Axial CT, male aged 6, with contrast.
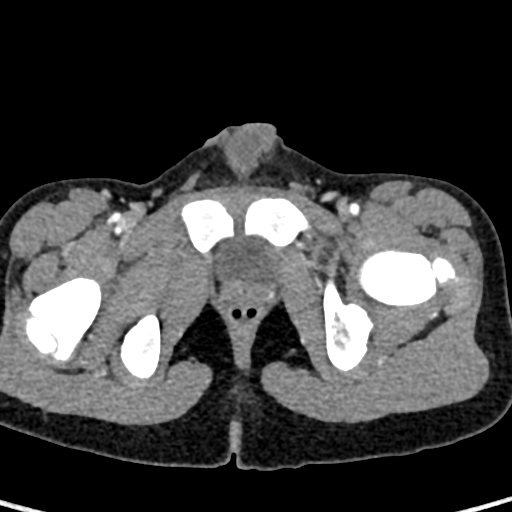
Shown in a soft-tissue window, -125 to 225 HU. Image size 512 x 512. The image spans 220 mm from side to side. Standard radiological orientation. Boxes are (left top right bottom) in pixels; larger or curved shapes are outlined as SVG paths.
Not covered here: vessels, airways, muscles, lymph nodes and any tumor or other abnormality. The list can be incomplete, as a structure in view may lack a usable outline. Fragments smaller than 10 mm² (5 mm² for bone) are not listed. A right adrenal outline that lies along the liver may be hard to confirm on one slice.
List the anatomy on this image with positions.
Right proximal femur at outline M79 278L88 279L98 287L99 304L95 315L69 356L58 359L54 352L41 351L26 332L28 321L35 317L31 304L40 295Z; 7.4 cm². Urinary bladder at outline M242 236L261 238L273 251L277 274L275 281L271 285L254 289L237 288L227 285L219 278L215 266L218 248L224 242Z; 5.1 cm². Rectum at (227 305 259 335); 1.3 cm². Prostate at (228 290 260 302). Left proximal femur: outline M387 251L421 255L431 266L437 259H443L450 264L454 277L441 282L436 278L434 292L423 301L403 305L386 303L365 290L360 282V272L370 257Z; 6.9 cm². The other bones are at (121 315 160 378); (182 200 233 252); (245 198 307 246); outline M330 283L344 305L355 304L360 307L372 324L367 336L365 353L356 365L347 370L335 366L327 353L323 301L326 287Z. Skin surface at outline M245 123H261L273 128L295 149L333 169L426 176L460 188L480 205L495 228L510 270L507 275L511 306V407L508 415L477 435L410 455L273 471L129 463L1 429V211L30 190L54 181L88 177L128 181L149 179L215 134Z.